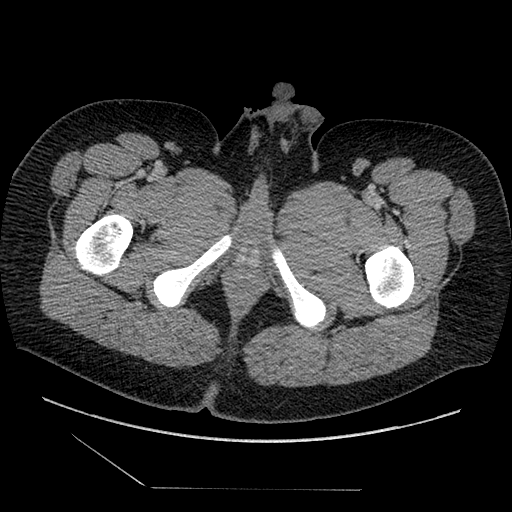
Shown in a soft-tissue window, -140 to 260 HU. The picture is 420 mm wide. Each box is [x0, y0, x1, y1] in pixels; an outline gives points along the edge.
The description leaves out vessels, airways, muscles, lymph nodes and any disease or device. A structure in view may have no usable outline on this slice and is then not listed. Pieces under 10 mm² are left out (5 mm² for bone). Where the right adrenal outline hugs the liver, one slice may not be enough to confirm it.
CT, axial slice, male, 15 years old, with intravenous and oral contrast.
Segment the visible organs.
- Gonad (testis): [300, 107, 320, 126]
- Right proximal femur: [75, 215, 133, 274]
- Left proximal femur: [364, 246, 414, 307]
- Other bones: outline 224,236 229,237 230,244 220,255 193,277 179,302 174,306 167,306 161,303 153,290 153,282 156,278 169,270 176,270 191,265; outline 277,250 283,256 289,270 297,282 304,289 318,298 325,307 325,314 323,319 313,326 306,326 302,324 295,316 295,308 292,297 273,257
- Skin surface: outline 281,83 292,88 298,102 320,114 324,128 370,118 424,122 463,136 485,155 501,186 510,219 511,239 510,290 489,357 479,365 450,373 375,407 301,423 258,424 229,421 205,411 151,407 95,385 22,349 12,332 1,290 1,221 14,173 41,134 59,118 81,106 122,98 161,100 189,106 223,134 247,110 267,105 275,87